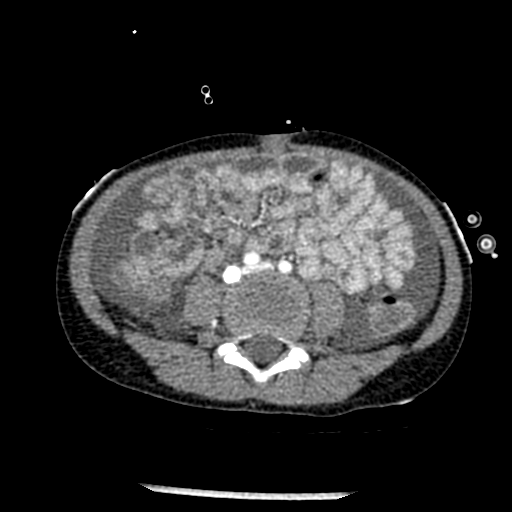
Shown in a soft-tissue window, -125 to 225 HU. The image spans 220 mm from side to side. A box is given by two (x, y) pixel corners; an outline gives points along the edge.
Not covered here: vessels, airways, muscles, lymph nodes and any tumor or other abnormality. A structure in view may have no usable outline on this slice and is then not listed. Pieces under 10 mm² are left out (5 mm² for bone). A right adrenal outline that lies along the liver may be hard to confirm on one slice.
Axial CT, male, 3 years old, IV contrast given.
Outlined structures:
| Label | Position |
|---|---|
| Large intestine | outline (144, 229) (153, 232) (159, 239) (161, 246) (160, 265) (171, 284) (171, 295) (160, 302) (149, 301) (123, 289) (117, 286) (111, 278) (112, 267) (119, 260) (126, 257) (129, 252) (132, 235); (310, 169)-(328, 184); (369, 292)-(415, 335) |
| Small intestine | outline (282, 154) (315, 156) (349, 168) (358, 167) (372, 175) (375, 193) (384, 196) (390, 208) (400, 210) (403, 220) (411, 226) (413, 264) (409, 271) (403, 273) (403, 280) (397, 288) (380, 283) (363, 292) (347, 293) (334, 279) (308, 280) (301, 277) (299, 260) (293, 250) (259, 253) (243, 246) (217, 268) (206, 270) (199, 266) (179, 279) (173, 279) (167, 273) (162, 266) (163, 244) (180, 231) (181, 225) (161, 223) (155, 229) (149, 229) (139, 224) (142, 212) (156, 207) (145, 195) (146, 183) (183, 164) (198, 165) (210, 171) (214, 166) (228, 164) (242, 156) |
| Bones | outline (226, 343) (232, 343) (236, 347) (236, 351) (260, 372) (267, 371) (272, 366) (286, 358) (292, 347) (298, 347) (302, 349) (308, 358) (305, 361) (301, 361) (300, 366) (297, 368) (290, 368) (276, 372) (269, 375) (264, 381) (258, 381) (248, 370) (237, 365) (228, 363) (224, 360) (224, 356) (219, 354) (218, 349) (220, 346) |
| Skin surface | outline (296, 130) (334, 132) (380, 150) (415, 174) (469, 223) (472, 238) (469, 320) (461, 346) (443, 375) (423, 393) (405, 403) (333, 417) (304, 417) (181, 405) (119, 385) (89, 367) (66, 337) (55, 292) (60, 245) (70, 217) (85, 193) (110, 171) (186, 140) (222, 133) (261, 134) |